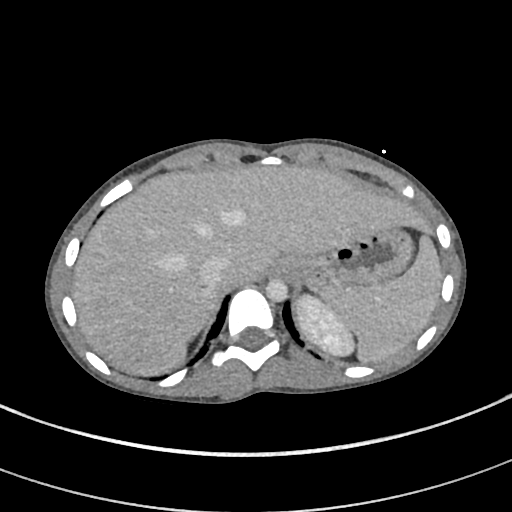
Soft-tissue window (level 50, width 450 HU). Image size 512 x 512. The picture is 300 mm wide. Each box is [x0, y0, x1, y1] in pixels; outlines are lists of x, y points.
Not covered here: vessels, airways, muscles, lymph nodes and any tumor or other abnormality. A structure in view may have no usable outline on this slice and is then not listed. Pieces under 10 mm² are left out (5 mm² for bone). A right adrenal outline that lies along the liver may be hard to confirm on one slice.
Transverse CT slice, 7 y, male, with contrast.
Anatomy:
- Spinal canal: outline 248,327 258,328 262,331 265,337 264,344 258,349 248,350 244,348 240,342 241,333 244,329
- Right lung: [208, 308, 224, 337]
- Left lung: [282, 304, 293, 330]
- Esophagus: outline 289,256 303,257 305,259 304,267 281,269 279,267 280,261
- Liver: outline 258,167 297,167 329,172 358,189 405,203 423,218 433,233 397,226 375,231 318,254 282,251 261,273 232,282 222,289 212,310 186,341 183,358 175,367 156,374 139,374 120,369 106,360 85,336 74,300 78,259 98,221 135,190 161,176
- Spleen: outline 423,235 433,243 439,263 440,286 435,307 419,333 403,347 381,359 362,361 357,355 355,332 346,319 322,298 318,289 329,286 353,289 398,278 416,260
- Stomach: outline 389,230 406,232 412,242 412,254 408,264 393,277 371,283 331,284 317,283 308,277 306,264 309,260 351,242
- Left adrenal gland: [299, 281, 316, 293]
- Left kidney: outline 303,294 321,300 342,318 351,332 354,343 353,350 349,354 340,356 328,353 307,338 299,325 296,309 298,297
- Skeleton: outline 66,297 68,297 71,300 74,306 76,320 73,325 70,325 68,323 62,309 62,302 63,299; [65, 238, 79, 266]; [86, 352, 109, 374]; outline 125,180 129,181 131,184 131,189 113,201 103,206 101,205 101,201 105,195 110,190; [159, 369, 186, 386]; outline 274,340 277,341 279,345 278,350 267,358 255,370 253,370 238,358 229,358 220,365 215,365 212,362 214,355 216,353 225,352 230,346 240,347 249,352 256,352; outline 246,289 257,291 265,299 272,317 272,324 266,329 255,325 248,325 233,336 230,334 228,322 230,305 235,295; [262, 157, 280, 163]; [345, 367, 372, 377]; [403, 186, 413, 197]; [417, 327, 436, 349]; [436, 224, 450, 247]; [441, 275, 453, 300]
- Outer skin contour: outline 303,138 345,142 390,160 411,174 447,212 463,247 465,290 459,311 442,340 411,368 376,383 321,393 262,392 226,403 181,403 133,395 110,387 81,367 52,325 44,291 48,265 58,240 95,191 128,165 174,146 209,139 266,144